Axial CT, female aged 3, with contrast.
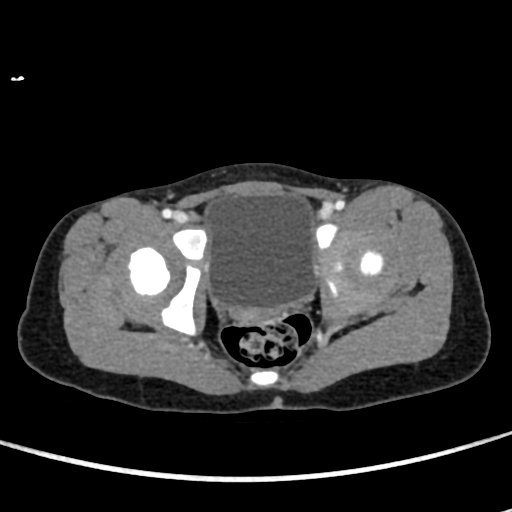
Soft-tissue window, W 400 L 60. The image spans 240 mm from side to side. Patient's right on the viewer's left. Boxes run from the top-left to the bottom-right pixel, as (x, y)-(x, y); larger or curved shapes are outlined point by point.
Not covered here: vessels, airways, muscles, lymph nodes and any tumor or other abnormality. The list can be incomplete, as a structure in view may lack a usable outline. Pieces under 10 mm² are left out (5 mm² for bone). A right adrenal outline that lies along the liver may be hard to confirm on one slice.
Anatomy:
- Right femoral head: (125, 246)-(169, 296)
- Urinary bladder: outline (237, 194) (291, 194) (309, 203) (318, 269) (317, 287) (310, 296) (282, 307) (224, 307) (212, 298) (208, 284) (208, 237) (204, 213) (213, 201)
- Rectum: outline (297, 311) (305, 313) (311, 320) (312, 334) (304, 351) (291, 366) (253, 370) (233, 362) (226, 355) (218, 336) (222, 325) (259, 325)
- Uterus and cervix: (228, 308)-(287, 323)
- Left femoral head: (358, 248)-(384, 277)
- Other bones: outline (188, 266) (196, 268) (200, 272) (192, 304) (192, 318) (195, 330) (192, 334) (179, 331) (166, 325) (162, 319) (161, 314) (162, 311) (169, 306) (172, 299) (183, 288) (186, 280) (186, 268); (173, 229)-(206, 259); (252, 371)-(277, 384); (316, 224)-(336, 248)
- Outer skin contour: outline (253, 162) (282, 164) (338, 178) (386, 180) (422, 192) (443, 206) (458, 224) (470, 248) (489, 319) (489, 349) (475, 374) (462, 385) (444, 393) (403, 399) (358, 411) (265, 411) (212, 415) (151, 411) (100, 399) (58, 384) (26, 362) (17, 339) (20, 317) (40, 250) (51, 230) (65, 215) (85, 204) (131, 190) (174, 182) (221, 166)